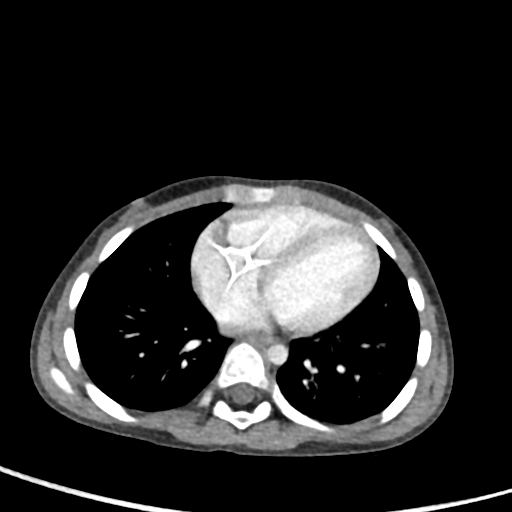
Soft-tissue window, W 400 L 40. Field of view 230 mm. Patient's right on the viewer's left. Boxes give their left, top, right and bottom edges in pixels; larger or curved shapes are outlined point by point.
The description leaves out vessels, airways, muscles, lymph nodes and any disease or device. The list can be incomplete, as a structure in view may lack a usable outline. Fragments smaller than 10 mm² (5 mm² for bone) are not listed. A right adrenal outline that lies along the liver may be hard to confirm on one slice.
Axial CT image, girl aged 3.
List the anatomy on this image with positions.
Spinal canal: left=230, top=383, right=255, bottom=404. The right lung is at outline (208, 204) (224, 204) (226, 207) (201, 228) (191, 246) (189, 287) (211, 317) (215, 333) (227, 341) (219, 366) (213, 376) (183, 403) (160, 409) (125, 405) (104, 391) (84, 365) (76, 338) (80, 301) (94, 273) (135, 232) (161, 218) with a hole (119, 327) (142, 334) (122, 340) (117, 332) with a hole (208, 335) (213, 341) (188, 354) (190, 363) (181, 371) (179, 361) (175, 359) (179, 348) (191, 337). The left lung is at outline (382, 252) (404, 278) (417, 314) (417, 349) (409, 375) (382, 409) (357, 419) (333, 420) (302, 411) (283, 393) (278, 383) (278, 371) (289, 359) (294, 343) (314, 344) (319, 348) (329, 336) (338, 344) (342, 341) (337, 330) (350, 320) (374, 290) (380, 276) with a hole (362, 341) (386, 341) (388, 345) (386, 349) (363, 350) (358, 347) with a hole (306, 356) (320, 368) (316, 376) (319, 389) (315, 400) (311, 398) (313, 391) (307, 392) (301, 384) (306, 374) (301, 361) with a hole (338, 362) (347, 364) (352, 370) (341, 376) (335, 371). Heart at outline (243, 204) (304, 205) (358, 226) (372, 240) (378, 253) (378, 273) (368, 293) (343, 317) (308, 335) (231, 335) (220, 331) (214, 316) (194, 289) (192, 253) (209, 224). The esophagus is at left=246, top=335, right=280, bottom=349. Right nipple region: outline (140, 198) (145, 199) (151, 205) (117, 221) (117, 219) (131, 207) (130, 204) (133, 201). The left nipple region is at left=375, top=217, right=396, bottom=235. The bones are at left=52, top=370, right=69, bottom=390; left=64, top=329, right=79, bottom=367; left=70, top=274, right=87, bottom=306; outline (89, 385) (94, 386) (119, 405) (130, 418) (129, 420) (122, 420) (114, 417) (99, 407) (91, 398) (88, 392) (87, 387); left=101, top=229, right=129, bottom=258; left=201, top=393, right=210, bottom=405; outline (220, 402) (225, 404) (233, 412) (251, 413) (262, 403) (266, 403) (269, 406) (269, 411) (266, 416) (262, 419) (244, 427) (238, 427) (230, 421) (216, 414) (215, 407); outline (241, 344) (250, 346) (261, 359) (263, 373) (266, 381) (262, 387) (247, 381) (238, 381) (228, 385) (221, 385) (219, 382) (220, 375) (228, 355) (234, 348); left=255, top=190, right=271, bottom=200; outline (276, 389) (295, 410) (319, 424) (321, 428) (312, 427) (299, 423) (287, 416) (274, 398) (274, 391); left=366, top=225, right=393, bottom=255; outline (412, 380) (415, 382) (415, 389) (410, 399) (394, 416) (390, 419) (385, 420) (383, 417) (384, 411) (396, 398) (406, 384); left=408, top=279, right=423, bottom=308; left=418, top=331, right=431, bottom=364. Skin surface at outline (204, 176) (328, 182) (363, 197) (404, 231) (423, 258) (436, 286) (452, 345) (453, 377) (449, 396) (439, 415) (427, 428) (404, 443) (362, 457) (249, 459) (228, 453) (171, 451) (94, 429) (62, 415) (43, 398) (31, 371) (32, 334) (50, 288) (73, 254) (104, 219) (123, 206) (170, 184).